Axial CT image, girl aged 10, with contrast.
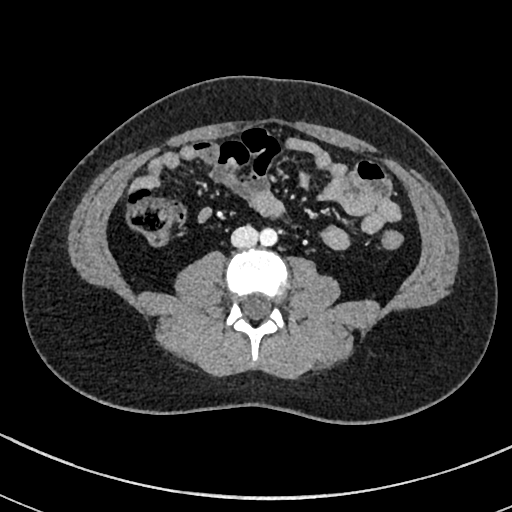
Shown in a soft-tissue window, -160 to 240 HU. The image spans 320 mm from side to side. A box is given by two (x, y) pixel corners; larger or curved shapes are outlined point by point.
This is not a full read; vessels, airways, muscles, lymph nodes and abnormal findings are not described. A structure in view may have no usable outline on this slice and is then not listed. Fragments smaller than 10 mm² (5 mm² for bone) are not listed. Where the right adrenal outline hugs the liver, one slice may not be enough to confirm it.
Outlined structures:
Small intestine: outline (254, 126) (268, 129) (282, 147) (287, 137) (314, 142) (329, 154) (333, 162) (346, 164) (351, 172) (362, 158) (378, 162) (393, 182) (390, 199) (400, 207) (401, 220) (388, 221) (377, 232) (365, 233) (360, 227) (363, 215) (348, 214) (335, 200) (316, 200) (330, 181) (331, 174) (315, 166) (313, 154) (286, 147) (267, 170) (269, 189) (286, 210) (276, 221) (265, 218) (225, 185) (213, 181) (209, 176) (212, 167) (199, 156) (191, 160) (181, 159) (172, 169) (164, 165) (159, 172) (160, 185) (157, 187) (146, 185) (128, 191) (136, 177) (148, 172) (147, 164) (156, 156) (166, 151) (177, 152) (181, 146) (192, 142) (209, 140) (219, 144) (224, 140) (234, 140) (242, 131); (298, 170)-(310, 191); (320, 224)-(351, 250). The large intestine is at outline (141, 188) (150, 188) (161, 198) (178, 199) (187, 208) (185, 220) (172, 225) (169, 241) (161, 247) (151, 247) (140, 233) (129, 228) (125, 222) (126, 197) (131, 192); (380, 229)-(404, 250). Bones at (227, 249)-(287, 296); outline (234, 304) (239, 308) (241, 314) (237, 319) (242, 319) (252, 328) (258, 328) (262, 324) (270, 320) (270, 315) (275, 309) (279, 312) (281, 316) (283, 322) (282, 326) (278, 326) (276, 330) (271, 333) (265, 333) (260, 338) (256, 359) (253, 359) (252, 357) (251, 341) (249, 336) (245, 332) (235, 329) (232, 323) (229, 325) (227, 323) (227, 319). Skin surface: outline (224, 76) (306, 80) (356, 94) (412, 129) (455, 176) (471, 201) (489, 244) (497, 283) (497, 309) (483, 356) (470, 375) (448, 396) (412, 415) (362, 425) (327, 423) (264, 407) (155, 415) (110, 407) (82, 395) (60, 379) (40, 357) (24, 319) (22, 278) (32, 237) (55, 192) (94, 147) (137, 112) (176, 90).